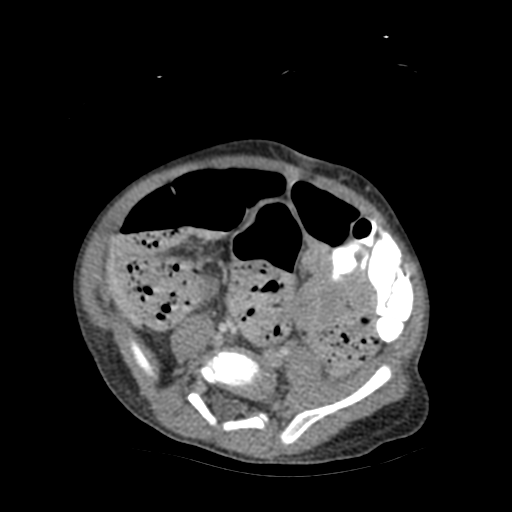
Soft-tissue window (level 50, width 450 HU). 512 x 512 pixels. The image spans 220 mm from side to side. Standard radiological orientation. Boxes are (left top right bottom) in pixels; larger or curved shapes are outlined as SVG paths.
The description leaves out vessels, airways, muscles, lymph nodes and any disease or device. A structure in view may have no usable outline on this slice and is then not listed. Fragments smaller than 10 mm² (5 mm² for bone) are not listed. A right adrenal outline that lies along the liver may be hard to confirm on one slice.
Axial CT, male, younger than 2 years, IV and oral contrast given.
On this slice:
- Liver: outline M111 235L114 237L113 273L115 281L124 298L143 324L142 328L136 327L131 324L120 313L110 293L105 274V258L108 242Z
- Large intestine: outline M228 166L263 168L307 180L345 198L362 214L351 224L347 239L337 247H330L303 233L305 245L295 265L299 282L291 299V333L284 343L271 348L257 347L248 342L226 305L231 248L228 238L191 236L169 250L171 255L193 259L200 271L217 278L221 286L210 304L192 310L176 327L167 331L153 329L143 322L115 275L116 233L126 211L140 197L187 170Z; outline M356 268L366 274L376 290L374 310L378 317L375 327L382 345L351 377L346 380H332L321 360L302 341L296 326H320L327 323L344 304L347 298L344 278Z
- Small intestine: outline M365 214L394 241L411 283V313L403 331L394 341H386L379 334L376 324L380 317L376 310L378 290L366 271L357 265L342 277L345 298L326 321L310 324L294 320L293 299L301 282L298 262L306 248V236L329 248H339L349 239L352 225Z
- Bones: (132 344 150 371); (188 393 215 424); (201 352 257 385); (224 414 266 430); outline M382 366L388 367L390 376L380 386L361 399L317 419L292 442L285 443L282 440V433L298 414L307 410L333 404L350 396L364 385Z
- Skin surface: outline M240 142L279 144L348 170L370 184L391 210L419 264L428 302L427 329L417 371L427 391L429 413L412 433L387 439L360 455L342 459L317 463L242 461L164 434L129 410L102 376L82 333L74 302L76 263L98 216L142 177L178 160Z